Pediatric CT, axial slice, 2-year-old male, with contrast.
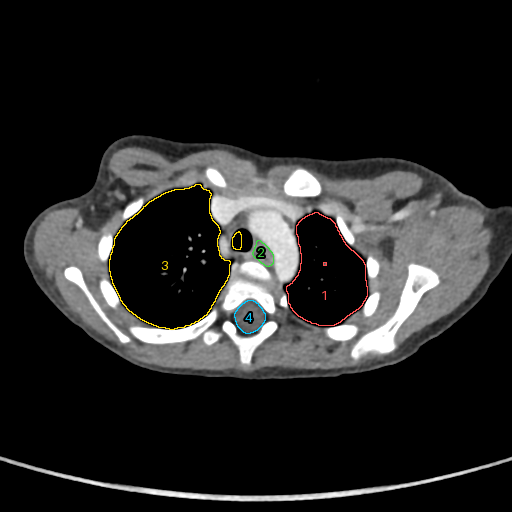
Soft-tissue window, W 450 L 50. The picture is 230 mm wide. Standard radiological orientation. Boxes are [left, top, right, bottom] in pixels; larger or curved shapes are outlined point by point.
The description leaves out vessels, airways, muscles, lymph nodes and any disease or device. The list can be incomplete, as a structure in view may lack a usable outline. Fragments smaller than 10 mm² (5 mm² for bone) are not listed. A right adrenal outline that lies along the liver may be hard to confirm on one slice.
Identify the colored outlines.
1: left lung
2: esophagus
3: right lung
4: spinal canal
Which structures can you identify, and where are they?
Right lung: outline 195,184 211,193 209,212 220,230 217,239 219,254 230,261 229,275 207,314 198,321 174,329 158,327 137,317 120,300 109,271 114,238 126,221 149,201 165,192; [232, 231, 241, 249]. The spinal canal is at [234, 300, 265, 333]. Esophagus: [252, 240, 273, 266]. Left lung: outline 314,212 335,223 345,243 365,264 365,300 358,309 334,325 311,323 298,316 288,303 286,286 298,274 301,262 296,225. The skeleton is at outline 70,267 76,268 81,273 85,287 92,298 97,303 99,309 113,326 127,338 127,340 121,340 116,332 103,319 98,317 99,313 83,289 66,277 65,271; [98, 236, 111, 258]; [101, 281, 117, 305]; [124, 202, 141, 216]; outline 210,314 214,314 215,316 212,322 207,327 207,330 217,336 217,338 212,343 207,343 202,334 184,341 168,343 150,343 138,338 132,331 134,328 179,330 196,324; [207, 169, 224, 186]; outline 237,281 247,282 263,289 270,295 273,300 273,310 270,312 267,311 257,300 252,297 244,299 232,309 227,309 224,306 224,301 231,285; outline 227,322 233,325 235,328 236,335 240,338 251,338 257,335 263,326 269,322 275,324 275,329 254,348 249,360 247,362 244,362 240,357 240,349 238,345 224,330 224,324; [242, 262, 265, 278]; [284, 170, 319, 195]; [328, 326, 355, 339]; [337, 218, 353, 242]; outline 413,264 431,270 437,276 438,282 422,294 411,313 401,323 394,334 394,345 391,350 386,352 369,350 354,356 352,352 357,343 364,336 385,324 396,312 408,277 408,269; [364, 293, 378, 314]; [368, 258, 378, 276]. The outer skin contour is at outline 141,135 229,144 276,156 325,159 390,157 414,162 479,200 510,205 510,263 479,301 455,323 409,356 384,367 336,376 287,379 182,375 142,367 109,350 69,320 39,287 25,256 26,235 35,219 49,207 84,191 113,144.